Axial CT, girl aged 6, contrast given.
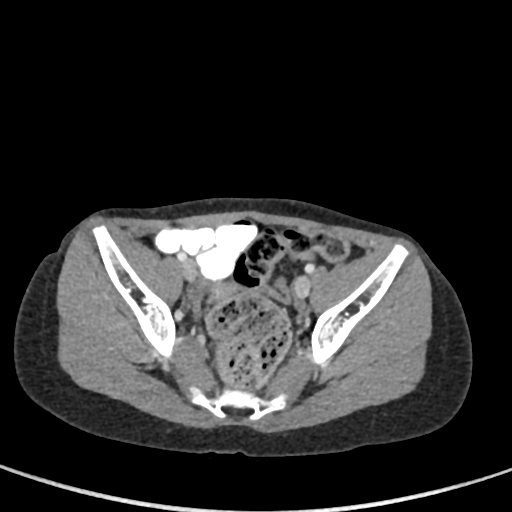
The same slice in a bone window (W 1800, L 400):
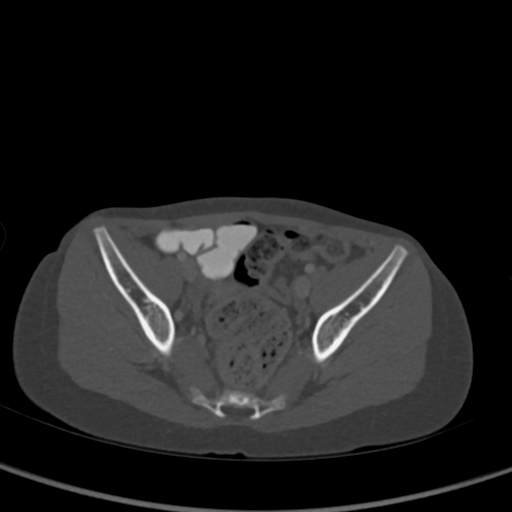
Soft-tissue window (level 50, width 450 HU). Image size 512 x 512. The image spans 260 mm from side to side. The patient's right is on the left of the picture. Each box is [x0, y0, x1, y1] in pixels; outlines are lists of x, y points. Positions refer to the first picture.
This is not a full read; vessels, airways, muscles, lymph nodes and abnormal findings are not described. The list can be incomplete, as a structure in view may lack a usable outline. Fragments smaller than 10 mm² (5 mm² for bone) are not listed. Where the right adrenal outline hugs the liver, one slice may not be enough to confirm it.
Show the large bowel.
Outline 280,226 337,234 351,244 349,256 337,263 319,257 306,262 280,258 272,274 275,278 284,276 294,292 291,304 276,302 285,314 255,335 214,339 205,324 209,310 205,293 210,282 225,280 232,274 238,256 260,231.
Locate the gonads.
At [186, 280, 209, 302]; [294, 299, 306, 311].
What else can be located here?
- Small bowel: outline 240,219 253,221 257,231 254,238 237,255 231,273 223,279 201,277 198,264 186,251 166,253 154,243 156,234 167,225 203,228 219,226
- Rectum: outline 284,317 291,322 291,342 267,381 254,391 241,391 228,387 220,378 214,362 214,350 217,343 223,340 252,338
- Bone: outline 100,226 105,227 137,276 169,308 174,322 175,341 168,357 161,354 145,336 133,310 108,275 93,231 94,228; outline 191,388 197,389 206,399 210,399 212,401 217,400 226,391 238,391 250,394 254,398 258,398 264,402 270,402 280,395 283,395 284,405 282,408 265,413 257,419 251,419 250,417 255,411 252,407 246,405 237,406 233,404 224,404 220,407 220,410 224,414 224,416 219,417 206,407 195,403 192,400 194,394; outline 397,244 402,246 407,254 384,294 350,330 340,346 324,362 325,365 315,362 312,356 311,338 318,318 357,289
- Body surface (skin): outline 217,197 299,200 394,228 414,239 453,288 469,329 471,377 465,398 452,418 435,431 404,441 322,457 253,459 232,454 172,453 113,443 77,429 37,405 23,390 16,375 14,330 24,292 40,263 75,225 95,212